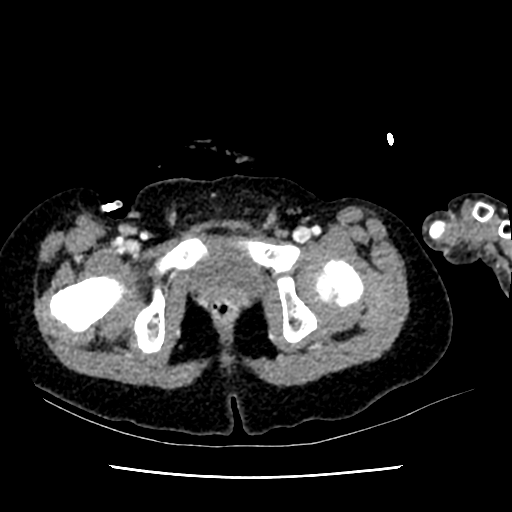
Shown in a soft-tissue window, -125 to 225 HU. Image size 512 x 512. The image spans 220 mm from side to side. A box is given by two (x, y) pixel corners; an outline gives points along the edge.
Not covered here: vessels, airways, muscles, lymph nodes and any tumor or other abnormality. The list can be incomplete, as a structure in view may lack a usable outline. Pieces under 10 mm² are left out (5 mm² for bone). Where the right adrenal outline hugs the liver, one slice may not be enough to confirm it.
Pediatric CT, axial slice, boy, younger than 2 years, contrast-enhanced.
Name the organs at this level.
Right proximal femur, urinary bladder, prostate, rectum and left femoral head.
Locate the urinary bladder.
Outline (216, 237) (238, 238) (247, 245) (265, 283) (263, 293) (255, 301) (249, 301) (241, 291) (223, 285) (212, 285) (196, 297) (190, 294) (193, 268) (208, 251) (206, 241).
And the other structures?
- Right proximal femur: outline (102, 276) (110, 277) (120, 282) (123, 287) (123, 294) (107, 312) (90, 326) (77, 332) (53, 314) (50, 300) (54, 294) (89, 278)
- Prostate: (205, 286)-(242, 305)
- Rectum: (211, 302)-(240, 331)
- Left femoral head: (317, 259)-(363, 306)
- Other bones: (134, 289)-(164, 353); outline (193, 238) (198, 239) (206, 249) (206, 252) (193, 265) (185, 269) (179, 269) (174, 266) (169, 267) (163, 271) (159, 269) (159, 263) (168, 252) (171, 251) (181, 242); (247, 241)-(299, 272); outline (283, 277) (290, 277) (292, 279) (295, 294) (316, 318) (315, 329) (296, 342) (289, 342) (283, 335) (282, 305) (277, 284) (277, 281); (430, 222)-(444, 237); (472, 202)-(493, 221); (498, 220)-(510, 238)
- Outer skin contour: outline (228, 168) (255, 168) (327, 198) (365, 200) (412, 224) (466, 194) (492, 198) (510, 210) (507, 214) (511, 230) (510, 283) (477, 265) (450, 266) (445, 271) (444, 280) (451, 306) (451, 334) (439, 360) (418, 379) (345, 419) (313, 421) (258, 435) (235, 431) (213, 437) (192, 437) (103, 419) (47, 393) (30, 374) (1, 306) (4, 302) (0, 271) (1, 239) (33, 208) (67, 190) (83, 188) (94, 192) (98, 196) (99, 208) (105, 214) (122, 218) (134, 212) (138, 194) (156, 182) (172, 178) (208, 178)